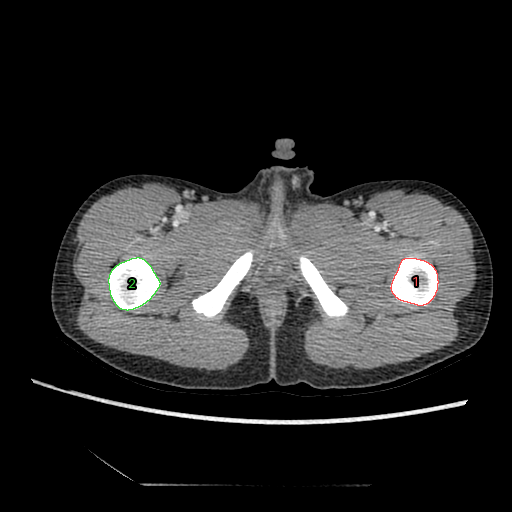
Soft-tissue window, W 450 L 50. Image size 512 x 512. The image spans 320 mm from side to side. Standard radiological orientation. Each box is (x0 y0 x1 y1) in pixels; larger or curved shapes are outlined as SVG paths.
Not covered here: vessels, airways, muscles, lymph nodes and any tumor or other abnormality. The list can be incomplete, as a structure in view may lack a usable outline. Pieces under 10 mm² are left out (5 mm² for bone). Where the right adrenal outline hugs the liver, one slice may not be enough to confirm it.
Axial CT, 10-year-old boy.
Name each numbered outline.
1: left proximal femur
2: right proximal femur
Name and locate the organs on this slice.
| Organ or tissue | Where |
|---|---|
| Right proximal femur | (108 257 160 310) |
| Left proximal femur | (390 258 438 305) |
| Other bones | outline M247 252H251L252 254V260L249 269L233 288L225 300L221 310L211 317H208L202 313H198L193 308V300L212 290L220 282L234 262Z; outline M301 257L307 258L313 264L328 287L345 304L347 310L342 316H329L324 311L311 286L302 274L300 267Z |
| Outer skin contour | outline M282 142L290 145L293 161L309 172L314 188L322 194H333L368 182L418 180L445 189L467 209L485 240L493 275L487 324L470 348L420 373L375 387L320 390L304 385L264 384L238 390H198L152 383L123 373L97 359L63 333L51 301L54 266L72 218L96 190L123 176L152 174L230 192L244 186L270 165Z |